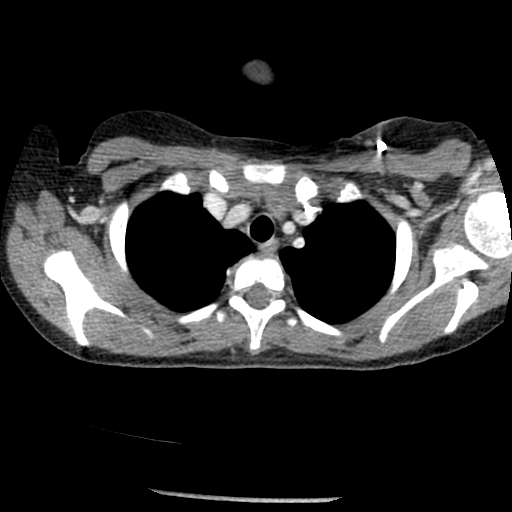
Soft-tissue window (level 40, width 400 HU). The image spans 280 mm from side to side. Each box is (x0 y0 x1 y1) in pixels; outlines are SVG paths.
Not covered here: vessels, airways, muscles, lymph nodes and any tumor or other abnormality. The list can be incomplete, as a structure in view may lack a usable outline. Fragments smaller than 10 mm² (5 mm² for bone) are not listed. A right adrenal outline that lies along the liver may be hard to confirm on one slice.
Transverse CT slice, girl aged 8, IV and oral contrast given.
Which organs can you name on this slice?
Right lung, spinal canal, esophagus and left lung.
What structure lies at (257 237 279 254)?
Esophagus.
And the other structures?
- Right lung: outline M163 192L198 196L201 206L224 230L240 232L253 246L225 269L221 287L213 299L187 311L173 309L143 289L126 257V230L132 215L142 204Z; about 30.1 cm² on this slice
- Spinal canal: outline M255 285L264 286L269 293L266 303L258 307L250 304L246 296L248 290Z
- Left lung: outline M353 202L365 203L389 227L395 241L393 272L385 290L374 303L350 319L332 323L309 313L300 304L280 253L288 247L300 250L306 244L304 231L328 206Z; about 29.2 cm² on this slice
- Skeleton: outline M61 251H69L72 254L76 265L92 285L93 290L99 298L117 308L121 313H113L98 307L88 309L84 313L82 320L86 344H81L76 339L67 316L63 288L59 283L50 278L45 271L44 264L46 260L51 255Z; outline M123 204L127 207L128 210L123 245L125 263L124 268H122L119 264L112 251L109 235L110 224L114 214Z; outline M179 173H182L186 178V185L189 188L188 192L182 193L169 188H163V184L167 180Z; (182 305 214 321); (210 170 227 191); outline M233 296H239L252 309L258 311L265 309L271 303V301L282 300L284 302V307L280 311L273 314L265 323L259 340V346L255 349L250 347L251 331L246 318L242 313L231 306L230 304V299Z; outline M251 259L258 261H263L265 259L274 260L279 265L283 276L282 288L280 290L270 289L261 281L255 280L250 285L243 288L235 289L234 282L236 278L237 269L243 263Z; outline M266 165L283 167L284 173L283 178L280 182L276 183L265 180L252 181L248 179L244 174L246 166Z; outline M303 177L309 179L315 185L316 192L307 200L301 202L298 200L296 195V185Z; outline M300 310L330 326L336 331V333H326L315 330L306 325L300 317Z; (338 184 359 201); outline M455 245H459L476 255L487 265V267L483 269L468 270L434 288L399 317L388 330L382 341L380 339V334L387 319L414 296L429 287L435 280L436 267L434 264V255L436 251L451 249Z; outline M402 222H405L411 232V259L404 279L394 289V276L396 267V234L398 227Z; outline M464 282H471L477 287L478 293L476 300L472 302L464 311L454 329L447 332L445 329L455 312L458 292L464 287Z; outline M489 192H500L504 198L509 229L507 234L510 240L507 243L510 245V253L503 257H493L477 249L471 243L465 230L464 220L469 206L476 202L482 194Z
- Outer skin contour: outline M134 110L167 112L219 134L289 143L334 140L396 117L463 124L489 152L510 207V300L500 321L486 335L457 351L410 365L378 370L137 368L91 363L64 353L35 330L1 286V212L22 152L37 129H49L61 154L73 159L83 151L101 123L117 114Z; outline M251 60H261L271 67L273 71V79L269 84L264 86H257L250 83L244 78L242 74V67Z